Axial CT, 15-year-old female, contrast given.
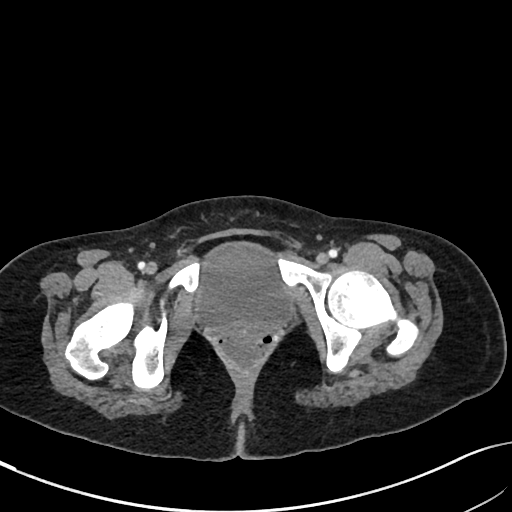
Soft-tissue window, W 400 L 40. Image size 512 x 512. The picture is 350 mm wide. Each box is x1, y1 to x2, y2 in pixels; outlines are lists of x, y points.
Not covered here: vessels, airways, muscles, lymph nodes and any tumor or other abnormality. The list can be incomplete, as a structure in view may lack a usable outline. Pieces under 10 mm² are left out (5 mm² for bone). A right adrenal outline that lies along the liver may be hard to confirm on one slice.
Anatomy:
The bladder is at outline [228, 242, 254, 243, 275, 255, 281, 280, 293, 295, 293, 310, 287, 319, 273, 324, 235, 319, 217, 325, 205, 325, 197, 319, 194, 300, 203, 259, 214, 248]. Rectum: x1=214 y1=327 x2=274 y2=371. Upper right femur: outline [126, 303, 133, 306, 130, 329, 116, 343, 98, 350, 97, 357, 107, 365, 107, 371, 97, 379, 88, 379, 71, 366, 70, 361, 65, 356, 66, 347, 75, 329, 82, 322, 107, 307]. Upper left femur at outline [348, 271, 364, 271, 375, 277, 387, 292, 394, 310, 401, 317, 418, 326, 419, 331, 406, 351, 394, 356, 386, 352, 386, 348, 398, 333, 398, 324, 392, 319, 388, 318, 366, 327, 352, 327, 338, 321, 331, 314, 328, 308, 329, 288]. The remaining bones are at x1=132 y1=318 x2=167 y2=388; x1=170 y1=263 x2=199 y2=291; outline [280, 259, 304, 265, 331, 277, 324, 296, 326, 313, 338, 322, 355, 328, 361, 335, 348, 356, 347, 362, 341, 369, 332, 371, 327, 366, 326, 336, 316, 312, 314, 300, 303, 283, 298, 282, 291, 286, 284, 281, 278, 262]. Body surface (skin) at outline [226, 196, 265, 196, 331, 216, 398, 224, 429, 232, 458, 247, 484, 276, 501, 313, 509, 351, 499, 379, 484, 393, 404, 431, 280, 459, 200, 461, 139, 455, 59, 433, 0, 408, 2, 265, 51, 240, 127, 228, 190, 202].